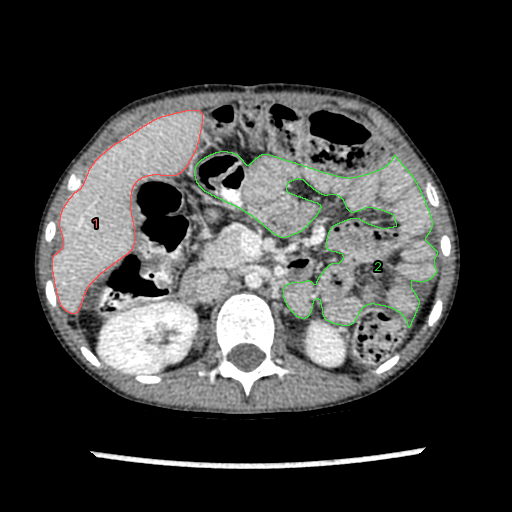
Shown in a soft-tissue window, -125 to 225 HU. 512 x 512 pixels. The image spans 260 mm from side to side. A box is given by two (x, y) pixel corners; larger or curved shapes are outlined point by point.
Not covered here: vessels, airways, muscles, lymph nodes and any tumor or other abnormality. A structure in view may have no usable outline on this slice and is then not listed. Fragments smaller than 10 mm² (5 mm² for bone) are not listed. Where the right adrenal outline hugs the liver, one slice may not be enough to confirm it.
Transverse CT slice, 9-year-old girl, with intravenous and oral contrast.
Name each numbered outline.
1: liver
2: small intestine
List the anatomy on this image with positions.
- Liver: outline (185, 110) (202, 113) (199, 140) (191, 159) (176, 175) (153, 174) (135, 183) (130, 196) (134, 226) (132, 249) (89, 285) (76, 313) (66, 311) (58, 300) (52, 272) (52, 257) (63, 244) (59, 227) (62, 208) (81, 187) (94, 161) (108, 148) (156, 118)
- Large intestine: outline (151, 177) (172, 180) (184, 189) (191, 217) (191, 240) (167, 296) (133, 303) (100, 319) (92, 309) (94, 294) (107, 271) (137, 246) (132, 197) (138, 184); outline (241, 100) (280, 102) (305, 110) (325, 107) (347, 112) (382, 133) (389, 144) (390, 157) (375, 169) (339, 175) (274, 153) (252, 152) (241, 129) (218, 135) (205, 122) (209, 108); outline (369, 307) (385, 308) (399, 316) (405, 324) (407, 335) (390, 356) (374, 365) (361, 366) (353, 359) (350, 348) (358, 319) (362, 312)
- Right kidney: outline (161, 301) (178, 302) (193, 310) (197, 326) (187, 353) (168, 368) (151, 374) (126, 373) (104, 362) (98, 355) (97, 342) (105, 323) (135, 306)
- Duodenum: (178, 264)-(198, 305); (284, 253)-(313, 280)
- Small intestine: outline (219, 151) (237, 154) (247, 165) (259, 155) (269, 154) (348, 178) (378, 170) (395, 155) (412, 175) (425, 200) (432, 220) (425, 239) (437, 251) (435, 274) (425, 281) (411, 281) (419, 304) (410, 326) (395, 309) (373, 303) (364, 306) (349, 325) (332, 323) (324, 318) (317, 298) (309, 315) (301, 318) (290, 310) (283, 297) (286, 284) (307, 280) (315, 284) (329, 264) (342, 259) (341, 253) (325, 246) (333, 225) (359, 218) (387, 228) (396, 225) (392, 214) (372, 207) (351, 212) (338, 195) (321, 194) (298, 178) (287, 184) (287, 191) (317, 202) (321, 207) (301, 231) (280, 237) (248, 213) (198, 185) (194, 175) (196, 164)
- Pancreas: (200, 222)-(244, 267)
- Spinal canal: (228, 343)-(263, 371)
- Left kidney: (305, 320)-(345, 366)
- Bones: (46, 222)-(55, 241); (46, 281)-(56, 305); (68, 175)-(80, 189); (81, 347)-(99, 366); (136, 375)-(159, 383); outline (240, 294) (254, 295) (267, 305) (273, 321) (269, 359) (275, 366) (287, 370) (281, 376) (276, 372) (260, 376) (252, 383) (248, 393) (239, 380) (229, 376) (225, 377) (219, 369) (225, 359) (240, 371) (251, 372) (267, 356) (256, 344) (246, 341) (235, 344) (225, 355) (222, 353) (216, 331) (218, 315) (223, 305) (232, 296); (376, 356)-(398, 373); (426, 184)-(438, 205); (428, 300)-(441, 325); (441, 236)-(450, 255)
- Skin surface: outline (269, 83) (321, 86) (363, 96) (386, 110) (420, 150) (445, 190) (457, 227) (459, 275) (445, 322) (424, 353) (401, 376) (379, 391) (343, 405) (290, 413) (222, 414) (164, 409) (120, 397) (72, 359) (53, 333) (40, 304) (34, 253) (48, 197) (65, 168) (97, 129) (130, 102) (161, 91) (197, 84)